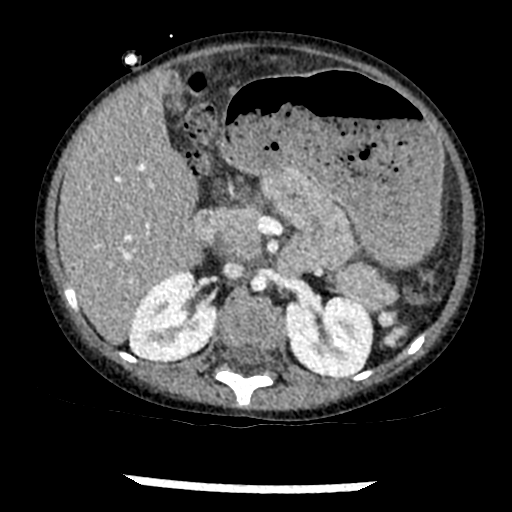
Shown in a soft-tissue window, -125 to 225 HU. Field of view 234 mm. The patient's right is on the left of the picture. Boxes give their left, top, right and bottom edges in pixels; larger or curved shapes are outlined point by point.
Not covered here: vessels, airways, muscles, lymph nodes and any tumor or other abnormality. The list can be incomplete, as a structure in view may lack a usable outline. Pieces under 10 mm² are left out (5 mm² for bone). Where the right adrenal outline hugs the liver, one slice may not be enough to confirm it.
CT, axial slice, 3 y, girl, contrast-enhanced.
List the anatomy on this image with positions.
[{"structure": "liver", "location": ["outline (158, 70) (161, 70) (158, 88) (169, 143) (185, 160) (199, 193) (188, 225) (204, 252) (196, 266) (164, 274) (139, 297) (129, 318) (125, 339) (114, 345) (96, 330) (64, 271) (57, 239) (60, 192) (69, 158) (86, 127) (119, 94)"]},
{"structure": "right kidney", "location": ["outline (180, 271) (189, 272) (193, 276) (191, 301) (194, 304) (212, 304) (217, 310) (209, 339) (199, 350) (174, 361) (155, 361) (141, 357) (133, 352) (129, 342) (129, 330) (136, 307) (159, 281)"]},
{"structure": "gallbladder", "location": ["left=161, top=69, right=179, bottom=91"]},
{"structure": "small intestine", "location": ["outline (197, 65) (202, 65) (207, 70) (210, 76) (211, 87) (209, 91) (205, 95) (200, 97) (194, 97) (186, 91) (184, 91) (182, 94) (186, 103) (186, 107) (182, 110) (174, 110) (169, 104) (169, 98) (171, 93) (180, 85) (189, 70)", "outline (283, 167) (303, 174) (342, 209) (362, 250) (361, 254) (345, 261) (333, 271) (319, 268) (310, 274) (306, 272) (300, 236) (277, 215) (259, 186) (260, 177)"]},
{"structure": "large intestine", "location": ["outline (205, 100) (214, 101) (217, 107) (218, 119) (212, 153) (212, 171) (206, 180) (200, 182) (195, 178) (185, 156) (176, 148) (175, 140) (180, 115) (188, 107)", "left=402, top=267, right=442, bottom=306"]},
{"structure": "duodenum", "location": ["left=192, top=209, right=216, bottom=246", "left=274, top=237, right=304, bottom=276"]},
{"structure": "pancreas", "location": ["left=215, top=206, right=261, bottom=263", "left=334, top=262, right=399, bottom=313"]},
{"structure": "stomach", "location": ["outline (329, 66) (355, 68) (396, 87) (421, 108) (441, 138) (444, 168) (439, 237) (432, 252) (412, 267) (393, 270) (375, 262) (360, 244) (343, 206) (302, 171) (283, 165) (264, 173) (250, 174) (230, 167) (222, 157) (222, 112) (236, 86) (255, 76) (305, 72)"]},
{"structure": "left kidney", "location": ["outline (337, 296) (353, 300) (366, 310) (372, 324) (372, 342) (360, 370) (345, 377) (328, 377) (308, 369) (292, 352) (285, 312) (288, 302) (297, 300) (318, 315) (324, 311) (328, 300)"]},
{"structure": "spleen", "location": ["left=382, top=324, right=407, bottom=347"]},
{"structure": "skeleton", "location": ["left=65, top=289, right=75, bottom=307", "left=120, top=353, right=135, bottom=362", "outline (226, 370) (238, 374) (243, 378) (248, 378) (256, 375) (266, 375) (270, 378) (272, 382) (269, 385) (255, 388) (249, 397) (249, 402) (246, 404) (240, 404) (237, 400) (237, 396) (233, 389) (226, 383) (216, 378) (218, 372)", "left=408, top=336, right=423, bottom=353"]},
{"structure": "outer skin contour", "location": ["outline (240, 31) (318, 36) (359, 49) (389, 65) (445, 117) (462, 144) (479, 185) (484, 216) (483, 255) (473, 298) (457, 332) (444, 350) (411, 380) (372, 403) (334, 417) (267, 423) (179, 411) (138, 398) (106, 379) (75, 350) (58, 325) (40, 280) (35, 247) (38, 195) (50, 158) (75, 118) (115, 79) (134, 72) (155, 55) (198, 38)"]}]